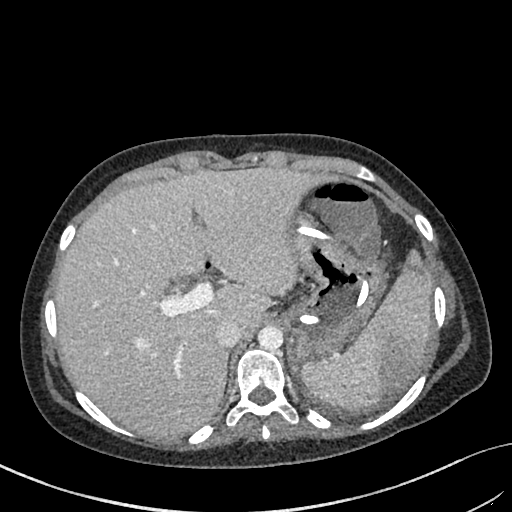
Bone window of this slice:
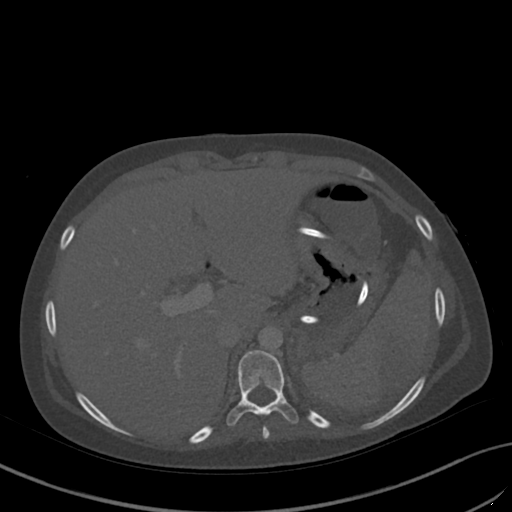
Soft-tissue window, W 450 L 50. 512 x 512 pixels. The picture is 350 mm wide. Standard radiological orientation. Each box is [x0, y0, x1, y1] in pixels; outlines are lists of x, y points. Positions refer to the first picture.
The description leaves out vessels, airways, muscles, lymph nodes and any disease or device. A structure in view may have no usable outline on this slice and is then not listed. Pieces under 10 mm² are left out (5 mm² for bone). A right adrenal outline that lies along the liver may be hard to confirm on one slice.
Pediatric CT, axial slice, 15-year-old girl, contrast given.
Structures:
| Label | Position |
|---|---|
| Spinal canal | outline 258,387 266,387 272,390 274,393 274,398 266,404 258,404 250,400 249,392 |
| Liver | outline 252,168 317,171 337,179 311,187 296,203 288,218 285,236 296,262 296,278 291,288 276,296 271,305 246,324 223,320 215,326 214,337 227,352 227,371 221,399 212,415 194,430 178,436 151,437 133,433 87,398 62,364 56,296 64,258 83,223 104,202 124,190 190,172 |
| Spleen | outline 414,248 423,256 429,269 431,315 425,355 413,382 395,398 367,409 346,409 320,399 304,384 300,367 309,361 339,358 347,352 387,296 407,255 |
| Stomach | outline 296,211 322,226 361,261 379,261 385,269 381,298 365,325 344,349 329,358 299,356 283,319 284,311 303,302 316,288 298,262 286,235 288,222 |
| Duodenum | [204, 260, 212, 271] |
| Large intestine | outline 340,180 361,186 373,201 379,217 381,234 381,251 375,259 365,260 357,256 321,220 305,208 308,192 312,188 326,182 |
| Bones | outline 50,300 54,304 56,316 56,332 54,336 48,331 45,321 45,308 46,304; outline 70,225 74,228 75,232 71,241 64,249 61,249 60,240 62,234 64,230; outline 77,392 81,393 90,401 115,426 128,432 131,435 109,428 92,417 78,401 76,396; outline 205,425 208,425 212,428 211,433 203,441 191,443 189,441 190,437; outline 250,350 260,350 266,354 272,354 279,362 284,377 282,392 293,412 297,415 297,423 289,422 278,411 274,410 267,415 246,411 233,425 228,425 228,415 241,399 237,382 238,364 244,354 with a hole 261,382 273,390 276,395 273,401 264,406 259,406 247,398 251,390; [262, 426, 269, 438]; outline 310,410 313,410 326,419 330,423 329,426 326,428 320,428 314,425 307,418; [358, 167, 373, 179]; outline 422,377 424,378 424,382 420,392 406,407 394,416 378,425 366,429 362,427 364,424 372,422 388,412; outline 417,215 422,216 429,223 432,230 432,238 430,240 420,231 417,226 415,221 415,217; outline 436,288 439,288 441,290 445,300 445,313 441,325 438,324 434,309 434,294 |
| Skin surface | outline 214,134 330,136 364,146 398,168 447,218 473,271 491,338 491,363 484,381 424,423 350,453 294,465 249,469 163,467 105,455 58,432 34,402 20,353 20,316 26,283 48,227 73,188 93,168 114,154 148,142 |